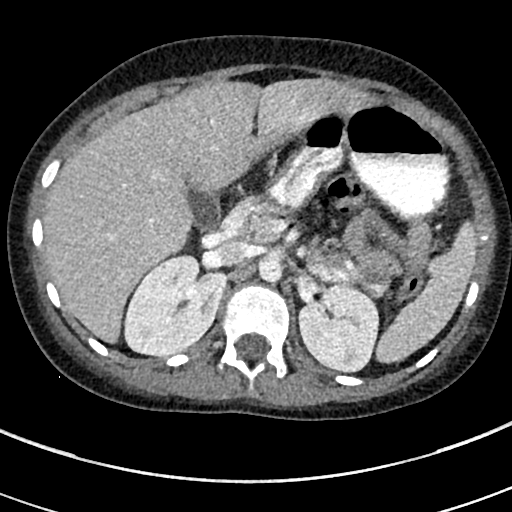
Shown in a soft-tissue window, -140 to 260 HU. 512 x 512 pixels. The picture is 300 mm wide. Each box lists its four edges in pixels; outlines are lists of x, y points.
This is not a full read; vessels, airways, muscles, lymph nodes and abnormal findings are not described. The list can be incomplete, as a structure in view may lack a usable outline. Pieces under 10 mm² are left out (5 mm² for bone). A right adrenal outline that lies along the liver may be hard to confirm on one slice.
Axial CT image, male aged 7, with contrast.
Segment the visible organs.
| Label | Position |
|---|---|
| Spinal canal | left=236, top=333, right=269, bottom=360 |
| Liver | outline (318, 77) (351, 84) (381, 100) (322, 113) (222, 189) (211, 191) (196, 185) (184, 187) (182, 194) (191, 229) (181, 248) (149, 268) (132, 288) (123, 307) (117, 342) (108, 343) (85, 327) (69, 311) (58, 292) (47, 260) (43, 231) (46, 196) (68, 159) (91, 137) (120, 118) (200, 84) (237, 80) (266, 87) (282, 80) |
| Gallbladder | left=184, top=187, right=221, bottom=231 |
| Spleen | outline (467, 218) (475, 230) (476, 253) (465, 291) (455, 311) (442, 329) (413, 354) (395, 364) (380, 363) (375, 357) (375, 347) (380, 336) (395, 315) (425, 286) (430, 278) (427, 272) (430, 261) (448, 251) |
| Stomach | outline (372, 103) (387, 103) (401, 108) (429, 127) (444, 144) (450, 163) (450, 181) (438, 209) (418, 220) (396, 217) (369, 191) (346, 159) (322, 181) (299, 211) (281, 215) (271, 210) (264, 199) (264, 191) (298, 138) (324, 116) |
| Pancreas | left=243, top=214, right=278, bottom=245 |
| Duodenum | outline (247, 193) (255, 193) (259, 195) (268, 211) (257, 211) (252, 213) (244, 222) (241, 228) (241, 236) (239, 238) (229, 239) (206, 249) (203, 248) (200, 238) (203, 235) (216, 230) (236, 203) |
| Small intestine | outline (355, 216) (362, 218) (370, 237) (378, 246) (401, 260) (408, 254) (406, 229) (412, 223) (430, 222) (432, 234) (442, 240) (444, 246) (429, 255) (425, 277) (416, 272) (394, 277) (386, 293) (379, 298) (350, 283) (316, 278) (305, 267) (309, 240) (314, 234) (341, 234) (348, 221) |
| Large intestine | outline (346, 169) (362, 184) (370, 203) (390, 227) (406, 241) (405, 257) (398, 257) (392, 251) (376, 242) (363, 217) (360, 215) (346, 216) (335, 209) (327, 200) (323, 190) (324, 186) (331, 177); left=397, top=274, right=424, bottom=301 |
| Right kidney | outline (183, 255) (197, 260) (196, 278) (209, 272) (225, 275) (226, 282) (215, 317) (205, 332) (181, 351) (168, 355) (137, 353) (124, 338) (124, 319) (130, 298) (151, 270) (170, 258) |
| Left kidney | outline (333, 285) (348, 285) (359, 290) (374, 303) (378, 314) (377, 336) (369, 360) (359, 371) (353, 373) (338, 371) (320, 363) (306, 348) (300, 333) (300, 309) (317, 301) |
| Skeleton | left=32, top=220, right=42, bottom=245; left=42, top=161, right=58, bottom=186; left=47, top=283, right=59, bottom=306; left=88, top=338, right=107, bottom=355; left=167, top=354, right=188, bottom=366; outline (249, 286) (259, 286) (276, 293) (284, 301) (287, 309) (287, 333) (281, 345) (285, 373) (281, 377) (277, 376) (276, 367) (266, 357) (271, 349) (269, 340) (255, 331) (243, 333) (233, 342) (235, 358) (241, 360) (251, 372) (259, 364) (263, 364) (263, 369) (251, 380) (235, 366) (221, 361) (227, 342) (224, 323) (228, 314) (228, 304) (237, 292); left=336, top=376, right=361, bottom=385; left=416, top=349, right=436, bottom=367; left=466, top=282, right=477, bottom=305; left=481, top=235, right=487, bottom=239 |
| Outer skin contour | outline (229, 34) (328, 38) (371, 46) (397, 56) (426, 73) (450, 95) (487, 149) (510, 199) (510, 285) (491, 335) (478, 357) (454, 382) (431, 397) (394, 411) (336, 421) (141, 409) (100, 397) (71, 381) (50, 362) (30, 333) (14, 293) (6, 247) (10, 198) (28, 152) (45, 128) (67, 106) (127, 59) (177, 40) |